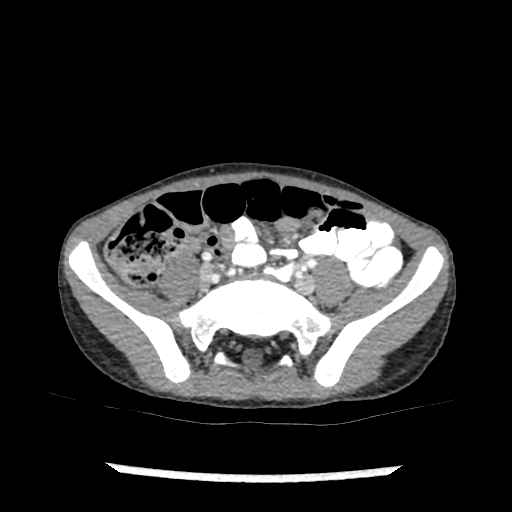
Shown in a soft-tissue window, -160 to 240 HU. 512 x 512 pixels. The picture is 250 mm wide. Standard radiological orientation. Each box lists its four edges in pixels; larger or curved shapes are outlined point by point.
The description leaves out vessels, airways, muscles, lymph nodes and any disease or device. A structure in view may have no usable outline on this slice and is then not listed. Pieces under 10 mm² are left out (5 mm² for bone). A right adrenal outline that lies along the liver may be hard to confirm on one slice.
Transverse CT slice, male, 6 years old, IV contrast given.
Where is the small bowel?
Outline (257, 177) (314, 188) (365, 205) (375, 216) (385, 220) (397, 235) (403, 263) (396, 277) (382, 288) (367, 288) (352, 279) (341, 260) (306, 252) (293, 262) (289, 280) (284, 282) (262, 272) (265, 268) (281, 266) (286, 260) (284, 257) (270, 256) (262, 264) (238, 266) (214, 259) (208, 249) (196, 252) (188, 249) (186, 244) (192, 234) (216, 234) (219, 230) (202, 208) (204, 190) (220, 182); left=300, top=264, right=307, bottom=272.
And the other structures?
- Large bowel: outline (196, 187) (203, 188) (200, 206) (207, 225) (186, 230) (188, 238) (185, 244) (166, 259) (154, 284) (142, 288) (128, 284) (105, 259) (103, 248) (108, 236) (143, 204) (160, 206) (156, 200) (158, 195); left=293, top=254, right=313, bottom=268
- Bone: outline (83, 241) (89, 247) (100, 277) (115, 295) (140, 313) (156, 317) (168, 325) (189, 368) (189, 375) (184, 380) (174, 382) (168, 378) (155, 348) (145, 333) (126, 314) (90, 288) (72, 269) (69, 264) (69, 255); outline (260, 279) (285, 286) (302, 296) (329, 319) (328, 330) (316, 338) (306, 354) (300, 352) (296, 335) (285, 329) (270, 335) (259, 335) (241, 334) (220, 327) (214, 331) (206, 348) (200, 349) (192, 337) (192, 328) (181, 322) (180, 312) (224, 286) (242, 280); left=215, top=353, right=226, bottom=363; left=280, top=356, right=291, bottom=365; outline (429, 247) (434, 247) (443, 258) (442, 265) (434, 280) (420, 294) (378, 322) (360, 340) (346, 360) (339, 379) (333, 385) (320, 384) (314, 377) (316, 367) (343, 328) (352, 321) (375, 313) (396, 298) (408, 285)
- Body surface (skin): outline (227, 163) (293, 167) (334, 178) (430, 225) (443, 236) (453, 258) (455, 300) (443, 343) (415, 381) (391, 395) (372, 400) (306, 409) (206, 410) (134, 391) (108, 377) (84, 355) (64, 318) (58, 289) (60, 251) (71, 227) (87, 214) (168, 178) (196, 168)